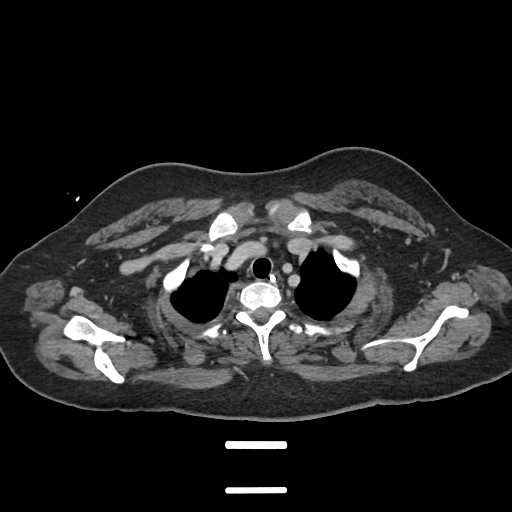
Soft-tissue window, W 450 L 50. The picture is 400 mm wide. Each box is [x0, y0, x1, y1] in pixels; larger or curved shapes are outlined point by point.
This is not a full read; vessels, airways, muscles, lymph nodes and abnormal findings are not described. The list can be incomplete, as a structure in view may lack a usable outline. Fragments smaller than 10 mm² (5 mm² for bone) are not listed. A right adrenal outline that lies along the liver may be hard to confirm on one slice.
CT, axial slice, 15-year-old boy, with contrast.
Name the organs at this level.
Right lung, spinal canal, esophagus and left lung.
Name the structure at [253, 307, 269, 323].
Spinal canal.
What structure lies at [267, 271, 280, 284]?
Esophagus.
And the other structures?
- Right lung: [172, 270, 235, 321]
- Left lung: outline 313,252 324,252 329,255 339,271 355,281 351,296 345,305 330,317 323,319 317,319 306,313 296,301 295,296 296,289 302,280 300,269 304,261
- Bones: outline 75,316 81,316 99,328 124,339 123,341 115,342 106,340 99,345 100,349 107,355 116,371 123,378 121,382 112,381 96,367 94,363 94,354 98,348 96,344 93,344 85,339 72,339 64,333 66,325; outline 186,260 188,261 188,264 184,278 174,288 169,290 166,289 164,287 165,277; [204, 325, 219, 337]; [209, 213, 236, 240]; outline 277,310 282,311 285,316 281,321 272,327 268,334 267,347 269,358 264,359 260,348 258,335 252,327 238,320 236,315 239,312 243,311 250,317 256,325 263,326 269,321 271,316; [240, 282, 280, 310]; [288, 212, 310, 232]; [290, 326, 301, 332]; [306, 324, 326, 334]; outline 334,250 336,250 346,259 357,262 359,266 359,272 357,275 342,270 337,265 333,254; outline 450,305 454,305 459,308 464,308 468,311 468,314 464,318 452,316 446,319 441,324 437,333 421,350 417,358 415,367 413,369 406,370 404,368 416,355 416,347 412,343 406,341 385,341 382,343 369,345 365,347 367,344 377,340 386,340 389,338 406,339 423,335 431,329 441,313
- Skin surface: outline 351,146 379,150 406,163 464,219 511,247 509,374 441,399 372,405 297,421 253,421 175,411 98,411 75,407 30,389 1,358 1,270 19,253 68,222 122,176 138,168 164,162 225,172 266,172 292,166 329,150